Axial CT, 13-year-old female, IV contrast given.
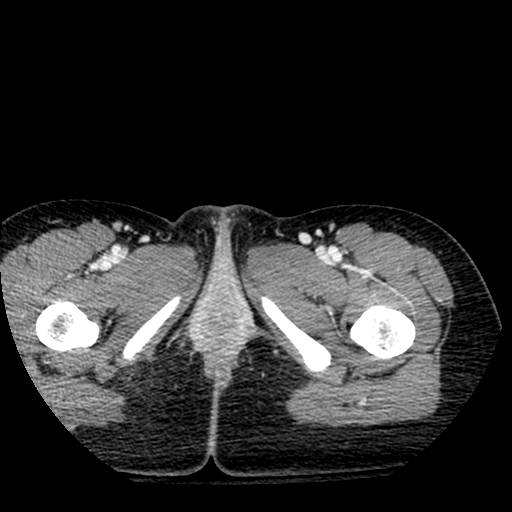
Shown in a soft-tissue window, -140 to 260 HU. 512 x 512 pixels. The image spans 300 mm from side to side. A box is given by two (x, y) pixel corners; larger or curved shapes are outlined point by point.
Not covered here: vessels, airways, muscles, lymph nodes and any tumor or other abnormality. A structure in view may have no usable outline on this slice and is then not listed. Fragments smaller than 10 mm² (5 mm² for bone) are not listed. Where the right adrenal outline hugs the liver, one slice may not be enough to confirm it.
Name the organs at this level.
Upper right femur and upper left femur.
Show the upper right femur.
At (36, 301)-(99, 350); area 8.2 cm².
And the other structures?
- Upper left femur: outline (376, 305) (381, 305) (404, 314) (414, 325) (415, 336) (411, 345) (404, 352) (388, 359) (373, 355) (350, 337) (351, 327) (363, 312); area 8.8 cm²
- Remaining bones: outline (176, 296) (179, 297) (177, 305) (156, 330) (156, 332) (142, 346) (142, 348) (134, 354) (132, 359) (125, 358) (123, 355) (123, 351) (130, 339) (148, 320); outline (262, 297) (266, 297) (272, 301) (296, 327) (327, 350) (330, 355) (330, 363) (323, 370) (313, 371) (305, 364) (303, 357) (296, 347) (266, 313) (262, 305)
- Body surface (skin): outline (66, 198) (120, 202) (169, 219) (201, 204) (249, 204) (281, 217) (338, 204) (402, 208) (432, 220) (467, 251) (493, 298) (501, 328) (484, 371) (455, 416) (428, 445) (386, 475) (317, 482) (231, 485) (225, 482) (217, 467) (208, 464) (194, 475) (190, 483) (141, 483) (105, 463) (64, 426) (34, 384) (10, 328) (0, 282) (1, 225) (23, 208)